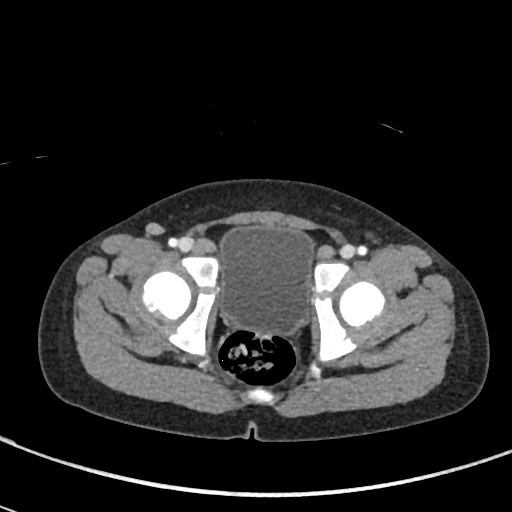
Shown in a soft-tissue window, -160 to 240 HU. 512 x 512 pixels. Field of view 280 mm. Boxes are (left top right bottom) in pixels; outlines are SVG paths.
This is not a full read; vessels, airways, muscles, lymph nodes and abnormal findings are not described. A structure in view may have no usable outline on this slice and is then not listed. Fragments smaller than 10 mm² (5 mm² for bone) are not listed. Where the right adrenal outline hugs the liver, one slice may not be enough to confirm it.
Pediatric CT, axial slice, male aged 6, with contrast.
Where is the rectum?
Outline M236 328L280 334L289 339L297 356L294 372L284 381L270 388L249 387L226 375L217 363L216 352L222 337Z.
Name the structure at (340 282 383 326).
Left femoral head.
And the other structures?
Right femoral head: (142 272 190 319)
Urinary bladder: outline M237 227L292 229L310 239L312 253L307 311L293 331L279 333L240 326L223 316L221 242L228 231Z
Other bones: outline M201 294H211L213 296V302L210 307L205 325L204 350L202 353H192L177 346L171 341L170 337L177 331L179 326L195 309L198 297Z; (183 258 217 285); (253 390 270 400); (315 264 347 291); outline M327 298L331 302L332 310L339 324L344 330L345 336L354 345L350 351L332 359H323L320 356V324L316 310V301L319 299L323 300Z
Skin surface: outline M236 178L296 180L344 192L398 221L451 262L473 288L487 328L489 362L484 383L476 397L451 415L410 427L358 437L286 444L250 439H200L151 431L93 415L60 399L49 387L40 366L38 326L46 293L63 261L94 235L162 198L199 184Z